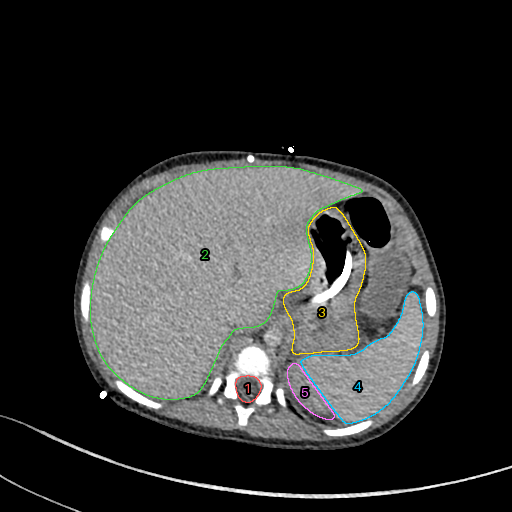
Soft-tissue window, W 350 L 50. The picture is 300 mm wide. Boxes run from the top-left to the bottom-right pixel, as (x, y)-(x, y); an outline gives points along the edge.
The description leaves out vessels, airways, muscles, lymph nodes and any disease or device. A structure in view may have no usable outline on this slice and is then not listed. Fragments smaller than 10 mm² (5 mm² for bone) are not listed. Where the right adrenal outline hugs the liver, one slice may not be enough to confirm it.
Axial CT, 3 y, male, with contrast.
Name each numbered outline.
1: spinal canal
2: liver
3: stomach
4: spleen
5: left kidney
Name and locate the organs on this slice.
- Spinal canal: (235, 375)-(261, 402)
- Liver: outline (244, 166) (300, 168) (362, 191) (323, 207) (312, 216) (306, 226) (311, 263) (304, 282) (293, 289) (277, 292) (271, 313) (264, 323) (238, 328) (231, 333) (197, 393) (178, 399) (146, 395) (129, 386) (107, 366) (94, 340) (90, 298) (102, 251) (128, 210) (154, 189) (192, 172)
- Spleen: outline (411, 291) (419, 298) (423, 322) (415, 363) (387, 405) (365, 419) (345, 423) (300, 361) (311, 355) (354, 354) (385, 337) (398, 321) (405, 297)
- Stomach: outline (330, 207) (336, 207) (343, 214) (365, 253) (363, 279) (354, 302) (359, 339) (355, 347) (347, 350) (295, 354) (291, 350) (293, 325) (283, 297) (301, 288) (308, 280) (313, 262) (308, 226) (319, 212)
- Large intestine: outline (361, 194) (376, 195) (381, 199) (393, 224) (395, 244) (411, 264) (393, 316) (378, 326) (366, 324) (359, 314) (359, 298) (368, 278) (369, 254) (340, 205) (343, 200)
- Left kidney: outline (292, 363) (296, 363) (300, 366) (331, 409) (334, 414) (334, 417) (332, 419) (325, 419) (313, 414) (305, 408) (295, 397) (290, 388) (287, 378) (287, 369)
- Bones: (82, 286)-(89, 316); (102, 228)-(111, 239); outline (119, 382) (126, 385) (145, 398) (156, 403) (157, 406) (152, 407) (131, 398) (119, 388); (211, 379)-(220, 392); (224, 373)-(236, 397); (236, 406)-(251, 425); (237, 347)-(267, 374); (256, 378)-(271, 403); (277, 390)-(283, 403); outline (362, 422) (368, 422) (369, 424) (364, 429) (355, 433) (346, 435) (330, 435) (327, 433) (328, 430) (346, 428); (414, 353)-(427, 382); (426, 289)-(435, 314)
- Skin surface: outline (209, 150) (290, 152) (352, 166) (388, 183) (415, 213) (443, 289) (443, 346) (433, 379) (421, 399) (383, 434) (366, 443) (339, 449) (249, 445) (203, 437) (152, 421) (117, 405) (99, 387) (82, 353) (74, 322) (76, 275) (88, 237) (108, 204) (141, 173) (173, 156)